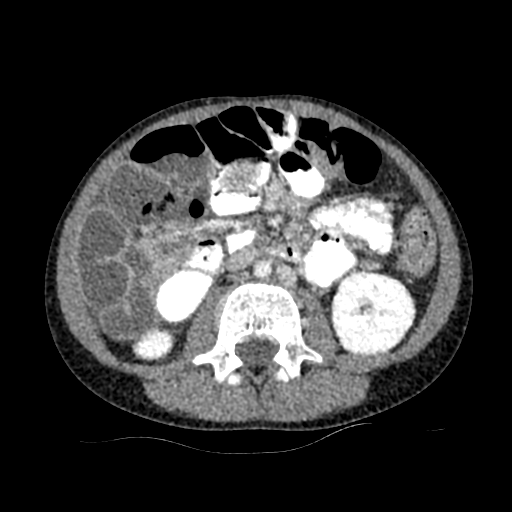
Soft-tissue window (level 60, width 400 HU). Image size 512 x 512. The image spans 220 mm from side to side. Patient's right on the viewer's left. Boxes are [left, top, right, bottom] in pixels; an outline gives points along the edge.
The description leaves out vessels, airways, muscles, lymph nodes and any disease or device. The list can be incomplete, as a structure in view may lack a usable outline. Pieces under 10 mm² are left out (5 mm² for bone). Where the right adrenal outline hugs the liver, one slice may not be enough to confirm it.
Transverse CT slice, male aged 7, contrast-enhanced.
On this slice:
Large intestine: outline 184,123 194,128 209,152 207,200 213,215 194,221 151,225 137,232 134,244 151,269 153,304 159,323 132,339 114,339 106,335 96,322 80,286 76,247 82,221 107,175 142,136 159,127; outline 300,114 346,126 374,141 382,156 376,178 364,185 339,184 327,180 293,144; [398, 202, 437, 282]; 43.7 cm²
Right kidney: [135, 329, 172, 361]; 1.8 cm²
Small intestine: outline 236,104 289,110 296,121 292,146 325,180 321,198 326,200 361,191 377,194 391,214 395,246 390,254 362,255 357,267 341,276 329,289 309,283 304,268 289,259 256,259 247,269 220,276 195,313 186,321 173,324 163,317 156,305 154,270 138,245 137,237 147,228 190,224 215,217 208,196 212,157 194,124; 51.0 cm²
Left kidney: outline 362,271 384,274 400,282 411,297 414,308 412,321 400,340 389,349 372,354 357,354 346,349 334,331 331,317 333,297 341,281; 10.2 cm²
Pancreas: [361, 258, 382, 269]
Bones: outline 248,283 279,286 290,294 297,306 303,343 321,356 320,362 303,359 298,375 289,376 286,381 279,379 277,373 282,366 274,360 279,342 253,331 234,345 234,353 242,364 230,373 239,377 238,382 229,383 226,376 221,381 216,379 214,366 210,362 193,362 197,355 210,351 216,344 220,316 228,295
Skin surface: outline 289,95 329,102 388,134 407,148 441,187 462,227 472,269 469,317 453,357 429,385 409,399 357,423 324,430 185,429 139,417 109,403 84,385 68,367 52,337 45,308 45,271 50,244 74,190 108,146 171,107 199,99 248,104